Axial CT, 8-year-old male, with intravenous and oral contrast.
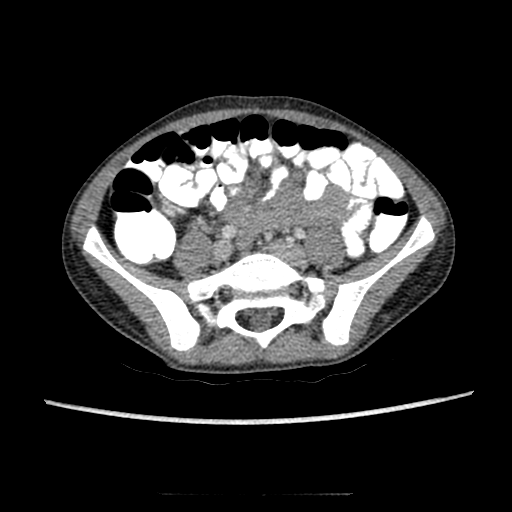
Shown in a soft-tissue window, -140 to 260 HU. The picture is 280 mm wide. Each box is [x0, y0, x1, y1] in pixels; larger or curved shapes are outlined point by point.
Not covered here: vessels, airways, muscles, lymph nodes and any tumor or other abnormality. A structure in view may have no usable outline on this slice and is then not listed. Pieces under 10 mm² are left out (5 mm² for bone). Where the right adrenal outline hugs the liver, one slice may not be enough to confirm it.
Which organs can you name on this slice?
Small intestine and large intestine.
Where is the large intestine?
Outline 250,113 265,113 345,132 349,141 343,147 323,145 305,148 280,144 268,136 217,140 209,143 193,161 169,163 159,173 153,194 175,219 173,249 166,258 144,264 126,258 114,240 109,201 111,185 119,169 139,147 159,134; [370, 195, 410, 252].
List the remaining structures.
Small intestine: outline 260,139 269,139 276,146 296,146 303,151 330,147 341,152 357,140 389,166 403,185 405,195 402,198 380,196 375,199 367,246 357,257 346,254 340,232 328,222 248,230 225,222 207,207 176,212 157,196 160,179 171,163 190,166 214,142 238,143
Bones: outline 92,227 95,228 112,257 129,274 148,285 169,290 182,300 189,314 199,326 199,333 191,347 186,350 172,347 167,326 153,302 121,274 83,248 88,231; outline 257,253 276,257 293,269 300,279 278,288 255,291 246,291 228,284 222,284 209,297 192,300 189,296 187,287 191,282 219,273 246,256; [198, 304, 215, 323]; outline 307,277 314,277 323,281 324,288 317,293 323,296 323,307 313,317 304,322 292,323 278,332 265,347 260,344 255,336 244,335 228,326 220,327 217,324 217,316 220,310 238,299 251,301 256,298 266,299 286,295 288,298 301,302 307,307 315,296 305,279 with a hole 271,305 282,306 285,309 285,313 281,322 268,330 251,332 239,326 234,319 234,314 238,309 248,306 263,307; outline 422,217 430,223 434,237 425,245 391,266 366,290 352,318 348,340 345,343 336,345 328,341 324,334 323,321 334,305 339,286 366,278 386,265 407,243
Skin surface: outline 219,95 291,96 325,106 401,153 428,178 447,205 455,238 453,261 447,277 429,299 357,356 336,365 282,372 205,375 178,371 112,328 86,303 70,281 62,257 62,231 70,204 86,179 112,152 160,118 190,102